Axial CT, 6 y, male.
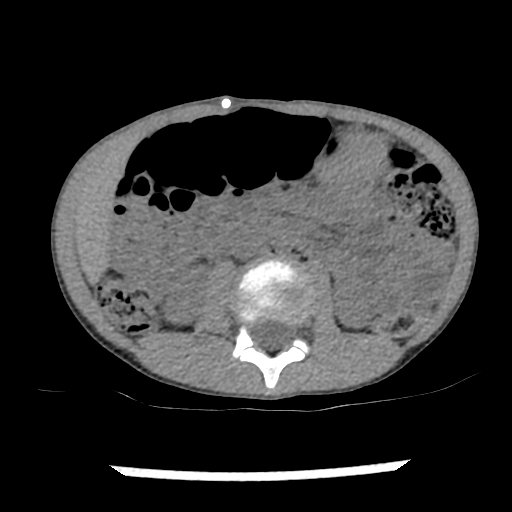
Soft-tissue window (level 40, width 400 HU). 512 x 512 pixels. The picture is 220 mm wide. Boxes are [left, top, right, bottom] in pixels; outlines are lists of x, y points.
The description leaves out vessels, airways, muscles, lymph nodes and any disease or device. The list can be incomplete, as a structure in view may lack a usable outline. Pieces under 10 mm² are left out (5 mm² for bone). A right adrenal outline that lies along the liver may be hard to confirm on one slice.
Anatomy:
Liver: outline 134,136 138,136 138,139 119,172 111,197 107,263 98,281 92,286 85,279 76,244 75,220 79,201 98,165 119,144. Large bowel: outline 108,267 133,277 150,293 156,303 160,319 159,328 156,331 143,335 124,333 104,313 95,298 94,290; outline 244,105 291,114 325,116 331,121 337,148 330,155 322,153 309,176 300,181 285,182 274,178 251,190 229,185 220,195 205,196 193,190 164,187 152,181 146,173 140,173 128,193 114,197 122,170 143,137 177,120 231,112; [371, 302, 435, 337]; outline 397,143 408,146 421,158 437,166 455,205 458,220 455,243 444,242 414,227 377,193 377,182 390,170 388,150. Small bowel at outline 143,174 150,182 166,190 186,190 209,198 222,196 229,187 250,193 272,181 294,184 312,175 321,186 337,191 372,187 373,192 411,228 455,249 445,291 439,301 402,299 375,314 360,274 352,269 332,272 316,244 305,235 287,229 262,227 250,230 225,257 199,256 179,268 166,282 160,304 136,277 110,264 112,203 126,197 132,191 136,178. The right kidney is at [163, 263, 208, 325]. Duodenum: [247, 229, 287, 239]. Stomach at outline 345,123 361,123 367,128 385,130 394,139 385,151 388,162 386,172 372,183 356,189 338,189 322,185 316,175 318,160 322,156 329,158 338,151 339,143 334,129. Left kidney: [332, 272, 371, 327]. The bone is at outline 242,329 245,330 252,341 250,346 268,358 275,358 283,352 294,347 295,346 293,344 296,340 303,342 307,350 304,353 303,358 300,360 286,364 280,371 274,386 268,387 266,385 263,372 254,363 241,360 238,356 235,357 233,355 233,351 237,343 237,337; outline 269,262 279,262 283,267 287,266 292,272 289,276 289,279 283,279 278,281 275,277 273,277 268,283 263,285 260,289 258,289 255,292 246,289 244,286 240,286 244,280 245,275 251,270; [259, 296, 269, 304]. The body surface (skin) is at outline 221,96 341,104 386,114 426,132 449,152 463,171 473,193 479,224 471,280 457,310 441,332 388,377 345,393 277,401 204,395 173,387 141,373 103,347 68,306 54,269 50,232 58,195 72,167 91,146 119,128 165,110.